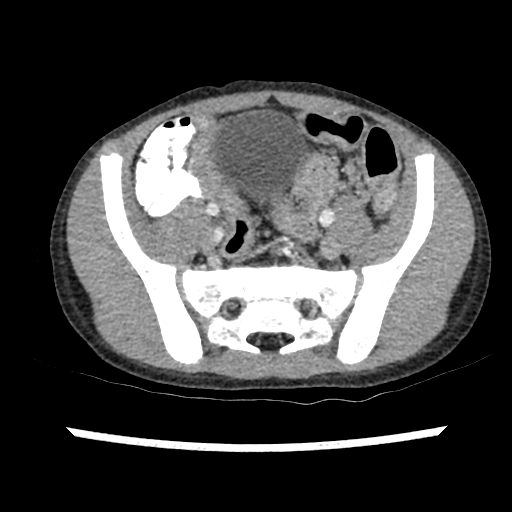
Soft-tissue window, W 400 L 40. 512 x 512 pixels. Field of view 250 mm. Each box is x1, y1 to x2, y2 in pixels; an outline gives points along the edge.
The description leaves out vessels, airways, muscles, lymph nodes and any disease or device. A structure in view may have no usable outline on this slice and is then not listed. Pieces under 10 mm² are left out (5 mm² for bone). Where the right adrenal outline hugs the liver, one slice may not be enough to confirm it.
Axial CT, boy aged 8, contrast-enhanced.
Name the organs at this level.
Small intestine, urinary bladder and large intestine.
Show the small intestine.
Outline [191, 113, 207, 113, 220, 119, 211, 138, 219, 192, 214, 200, 187, 197, 165, 215, 149, 215, 134, 194, 138, 154, 157, 126, 175, 116].
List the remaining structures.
Urinary bladder: outline [259, 109, 280, 110, 288, 114, 297, 124, 305, 143, 304, 156, 294, 179, 281, 194, 267, 203, 259, 203, 235, 190, 222, 175, 213, 149, 214, 136, 227, 121]
Large intestine: outline [223, 186, 227, 186, 232, 189, 243, 200, 251, 219, 255, 238, 254, 245, 250, 250, 233, 258, 226, 258, 220, 253, 222, 243, 229, 230, 229, 223, 221, 203, 220, 191]; outline [313, 151, 335, 154, 340, 161, 340, 175, 335, 196, 317, 215, 320, 238, 315, 245, 308, 245, 280, 231, 272, 221, 270, 209, 296, 180]; outline [304, 109, 342, 116, 359, 112, 366, 122, 379, 122, 389, 131, 402, 158, 402, 170, 390, 210, 380, 216, 374, 213, 371, 195, 356, 156, 349, 148, 308, 139, 296, 119, 296, 114]
Bones: outline [112, 153, 122, 158, 122, 200, 132, 235, 150, 259, 176, 269, 176, 288, 200, 339, 202, 354, 195, 363, 180, 362, 166, 349, 144, 283, 109, 228, 105, 217, 100, 157]; outline [294, 265, 326, 271, 352, 270, 356, 275, 352, 298, 332, 319, 312, 298, 296, 298, 292, 302, 300, 320, 325, 318, 332, 331, 328, 341, 294, 352, 280, 352, 295, 339, 284, 331, 249, 333, 245, 340, 256, 347, 258, 353, 232, 349, 211, 341, 208, 328, 212, 319, 236, 320, 247, 302, 242, 297, 229, 297, 215, 313, 206, 317, 188, 301, 183, 290, 182, 274, 188, 269, 211, 271]; outline [430, 153, 434, 157, 434, 209, 428, 234, 395, 285, 372, 348, 360, 361, 344, 363, 337, 356, 339, 340, 363, 283, 361, 270, 365, 266, 386, 262, 403, 245, 411, 229, 416, 205, 415, 158]
Skin surface: outline [239, 80, 309, 81, 353, 93, 420, 126, 441, 141, 463, 165, 485, 211, 492, 267, 477, 319, 463, 340, 444, 359, 411, 377, 368, 389, 204, 391, 159, 385, 128, 375, 101, 360, 70, 325, 54, 287, 49, 232, 60, 194, 79, 159, 95, 141, 115, 127, 174, 96, 201, 86]